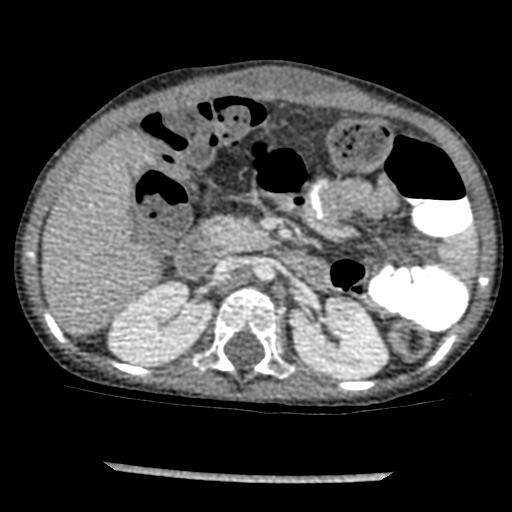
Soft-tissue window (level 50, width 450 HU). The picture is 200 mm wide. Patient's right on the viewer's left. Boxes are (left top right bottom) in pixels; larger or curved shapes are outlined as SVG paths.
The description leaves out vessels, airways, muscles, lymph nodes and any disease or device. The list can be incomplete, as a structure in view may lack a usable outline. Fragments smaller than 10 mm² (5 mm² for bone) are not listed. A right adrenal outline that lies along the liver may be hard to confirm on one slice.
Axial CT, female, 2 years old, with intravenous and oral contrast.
Anatomy:
| Organ or tissue | Where |
|---|---|
| Spinal canal | outline M241 334H249L255 337L263 343L266 350L265 354L258 361L244 367H239L235 365L226 357L224 353L225 344L234 336Z |
| Liver | outline M122 129L138 131L153 148L150 157L130 177L125 227L159 261L163 270L158 279L107 321L87 332L73 335L56 320L45 294L42 246L46 220L80 163L102 141Z |
| Pancreas | outline M217 217H234L250 222L271 237L274 242L269 247L259 251L227 255L216 254L210 250L206 243V225L210 220Z |
| Duodenum | outline M198 222L201 223L202 226V235L205 248L213 256L214 260L198 276L191 279H185L178 271L174 262V250L181 238Z; outline M199 172L208 177L216 185L215 201L210 209L197 207L192 200L189 180L191 176Z |
| Small intestine | outline M398 131L436 141L448 151L461 171L473 207L478 234L473 288L460 316L440 330L431 329L405 315H380L359 296L317 289L282 261L286 252L320 258L355 255L373 268L384 262L423 265L432 261L436 244L416 233L407 205H400L392 215L374 221L358 215L347 217L346 222L356 226V235L352 239L335 242L290 215L278 212L248 182L238 179L246 154L254 145L266 143L295 147L317 174L369 180L378 175L385 165Z |
| Large intestine | outline M224 93L265 101L270 106L271 117L234 147L221 149L210 165L186 181L184 187L191 210L190 222L167 253H158L147 247L129 225L134 181L155 159L157 151L132 121L151 110Z; outline M352 117L379 118L386 121L392 129V140L385 159L378 167L367 173H341L334 168L328 155L326 146L328 131L336 122Z; outline M399 320L414 322L421 326L428 333L431 344L428 351L421 357L413 360H405L398 355L391 345L388 339V332L391 325Z |
| Right kidney | outline M170 281L180 282L187 288L189 305L205 302L210 305L209 316L200 335L184 351L159 366L137 365L118 358L108 348V336L115 319L151 289Z |
| Left kidney | outline M333 297L356 301L379 332L388 356L384 366L372 375L356 379L338 378L313 369L300 357L291 331L293 315L300 313L315 319L325 335L335 342L337 334L326 322L324 309L326 301Z |
| Bones | (45 314 64 342); (114 362 147 375); outline M243 289H252L266 296L276 310L275 314L278 317L273 323L279 330L276 329L274 332L276 340L281 343L282 351L279 356L294 367L288 377L281 378L272 373L256 370L255 367L265 357V351L261 341L249 328L234 331L223 345V352L233 368L231 370L205 366L198 370L190 367L188 359L194 353H205L214 343L217 318L227 298Z; (340 381 373 390); outline M451 336H454L455 339L447 352L436 363L433 365H429L428 363L446 341V339Z |
| Skin surface | outline M244 60L301 62L394 90L448 122L481 163L501 218V281L495 304L479 336L463 356L428 387L398 399L361 407H286L154 395L106 387L73 375L50 356L34 334L16 291L14 244L28 196L48 159L89 116L134 84L180 68Z |